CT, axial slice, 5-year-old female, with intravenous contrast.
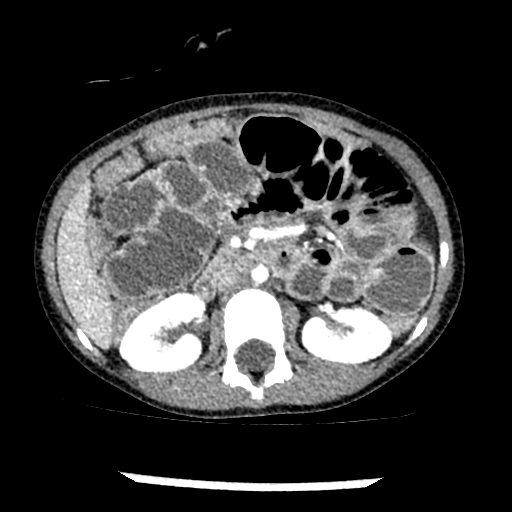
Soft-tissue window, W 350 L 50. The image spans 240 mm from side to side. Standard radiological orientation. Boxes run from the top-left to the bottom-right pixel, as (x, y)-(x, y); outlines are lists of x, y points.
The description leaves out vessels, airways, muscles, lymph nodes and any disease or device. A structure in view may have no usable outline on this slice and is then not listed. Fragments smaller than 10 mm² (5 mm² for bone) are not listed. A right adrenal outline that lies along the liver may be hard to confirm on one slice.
Anatomy:
| Label | Position |
|---|---|
| Liver | outline (87, 179) (90, 181) (90, 192) (84, 222) (85, 244) (91, 267) (107, 292) (111, 304) (112, 337) (107, 347) (96, 344) (76, 321) (64, 298) (57, 271) (60, 225) (73, 196) |
| Large intestine | (87, 215)-(114, 269); outline (224, 117) (239, 119) (233, 137) (194, 138) (179, 155) (150, 158) (140, 170) (119, 181) (104, 194) (95, 195) (95, 171) (107, 161) (115, 158) (124, 148) (140, 145) (150, 136) (180, 124) (193, 124) (206, 118); outline (150, 296) (158, 296) (159, 299) (141, 312) (129, 323) (123, 332) (118, 344) (114, 345) (113, 302) (118, 299) (135, 299); outline (305, 117) (315, 119) (356, 136) (365, 138) (370, 142) (356, 147) (348, 147) (338, 138) (328, 135) (319, 130) (314, 125) (305, 120); outline (381, 314) (388, 314) (392, 316) (416, 314) (417, 318) (409, 330) (395, 337) (390, 326) (380, 317) |
| Small intestine | outline (262, 112) (294, 116) (351, 150) (370, 146) (403, 173) (415, 197) (416, 233) (433, 248) (433, 288) (419, 310) (406, 314) (389, 313) (378, 309) (363, 296) (351, 302) (335, 301) (325, 296) (314, 302) (286, 293) (284, 284) (307, 251) (316, 246) (343, 248) (319, 211) (242, 228) (223, 229) (197, 274) (177, 287) (134, 297) (116, 297) (107, 290) (101, 278) (103, 264) (132, 234) (115, 235) (108, 230) (101, 215) (101, 205) (106, 196) (123, 182) (131, 181) (165, 160) (183, 161) (188, 145) (194, 140) (216, 138) (232, 145) (242, 121) (251, 114) |
| Right kidney | outline (177, 293) (191, 293) (202, 300) (205, 305) (203, 315) (175, 327) (162, 327) (157, 336) (166, 344) (173, 344) (185, 334) (194, 334) (201, 343) (198, 357) (187, 367) (173, 371) (149, 372) (133, 368) (120, 353) (120, 344) (126, 331) (143, 312) |
| Duodenum | outline (290, 244) (296, 246) (301, 254) (292, 271) (284, 278) (278, 276) (269, 267) (261, 264) (245, 271) (237, 269) (224, 271) (217, 280) (213, 296) (209, 299) (200, 297) (194, 290) (194, 284) (201, 272) (212, 257) (221, 249) (243, 254) (259, 250) (275, 250) |
| Spinal canal | (234, 340)-(274, 371) |
| Left kidney | outline (346, 307) (368, 310) (389, 328) (392, 334) (391, 341) (380, 354) (362, 362) (341, 362) (315, 355) (304, 346) (303, 326) (314, 317) (320, 318) (329, 329) (345, 335) (352, 332) (354, 330) (352, 326) (339, 321) (335, 316) (337, 310) |
| Skeleton | (77, 329)-(92, 349); outline (245, 289) (266, 292) (279, 307) (283, 325) (284, 354) (292, 374) (282, 383) (276, 382) (265, 386) (265, 377) (274, 368) (276, 355) (274, 348) (270, 343) (256, 337) (241, 343) (233, 353) (235, 364) (238, 371) (247, 376) (253, 386) (261, 387) (260, 399) (252, 397) (252, 393) (244, 387) (232, 387) (222, 379) (227, 358) (224, 310) (229, 300); (412, 317)-(426, 338); (440, 242)-(448, 266) |
| Outer skin contour | outline (268, 91) (310, 94) (340, 102) (399, 130) (428, 155) (451, 192) (461, 225) (464, 267) (457, 305) (442, 333) (419, 359) (377, 389) (341, 407) (314, 413) (230, 419) (196, 419) (157, 409) (87, 369) (69, 352) (51, 326) (38, 294) (34, 272) (35, 231) (42, 203) (58, 173) (78, 152) (147, 112) (193, 97) |